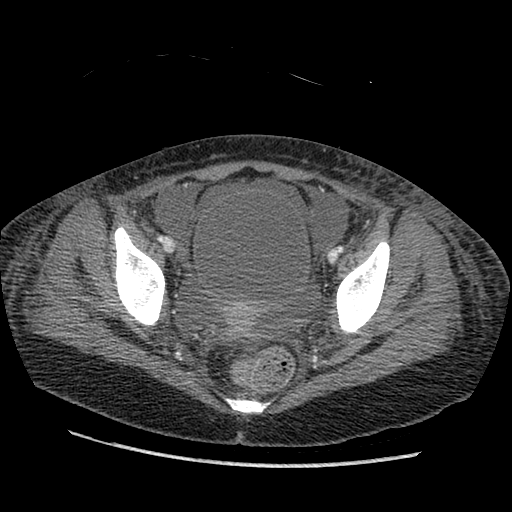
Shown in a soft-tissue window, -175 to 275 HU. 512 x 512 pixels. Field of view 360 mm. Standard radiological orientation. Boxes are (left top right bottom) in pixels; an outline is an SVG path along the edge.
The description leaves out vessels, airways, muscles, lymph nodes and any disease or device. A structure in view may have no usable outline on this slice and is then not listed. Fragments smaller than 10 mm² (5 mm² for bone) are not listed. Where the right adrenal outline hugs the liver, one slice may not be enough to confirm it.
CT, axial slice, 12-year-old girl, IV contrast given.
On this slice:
- Bladder: outline M250 189L272 192L286 200L301 218L310 249L309 272L302 290L289 302L266 311L233 309L213 299L202 285L193 261L194 234L201 214L216 200Z
- Rectum: outline M272 345L282 346L293 355L295 367L291 378L281 388L268 395H256L244 390L231 376L226 365L228 360L235 354L255 352L265 346Z
- Bone: outline M119 227L125 230L131 242L140 251L157 264L164 277L161 308L158 318L151 324H144L136 319L126 309L119 297L115 277L116 244L114 239L115 231Z; outline M227 399L256 401L260 404L266 405L260 412H243L234 409Z; outline M380 242H385L389 247V261L380 301L376 310L363 325L353 332L345 331L339 324L336 306L337 289L344 278L362 264Z
- Body surface (skin): outline M233 134L300 138L365 158L430 194L491 247L510 277V296L487 363L463 400L408 427L388 429L336 445L274 449L214 445L149 433L64 401L35 383L16 344L1 295V229L34 204L97 174L171 146Z